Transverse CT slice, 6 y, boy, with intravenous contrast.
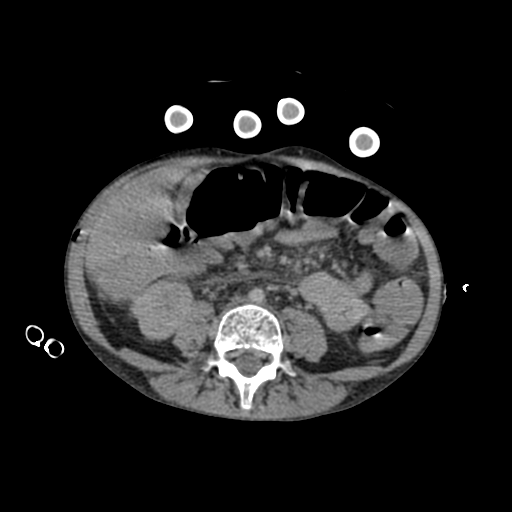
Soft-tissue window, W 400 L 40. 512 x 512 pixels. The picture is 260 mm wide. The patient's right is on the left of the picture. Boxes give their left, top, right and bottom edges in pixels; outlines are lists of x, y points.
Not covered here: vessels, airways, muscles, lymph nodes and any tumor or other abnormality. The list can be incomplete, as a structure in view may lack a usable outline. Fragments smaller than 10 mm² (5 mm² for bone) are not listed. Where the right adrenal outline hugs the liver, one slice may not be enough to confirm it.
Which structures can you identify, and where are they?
| Label | Position |
|---|---|
| Liver | outline (169, 165) (186, 166) (190, 169) (167, 187) (168, 212) (163, 221) (131, 251) (87, 269) (85, 258) (88, 240) (98, 216) (108, 202) (132, 178) |
| Large intestine | outline (253, 158) (354, 178) (386, 195) (393, 203) (392, 208) (383, 220) (373, 226) (352, 227) (347, 223) (337, 224) (322, 219) (303, 219) (293, 223) (286, 219) (246, 245) (218, 248) (209, 243) (199, 243) (189, 248) (169, 271) (119, 304) (98, 295) (91, 280) (92, 272) (131, 254) (171, 218) (172, 193) (184, 177) (210, 166); left=357, top=317, right=407, bottom=354 |
| Right kidney | outline (160, 281) (173, 281) (183, 284) (191, 292) (192, 298) (183, 319) (175, 330) (166, 337) (155, 339) (145, 334) (132, 311) (132, 306) (142, 291) |
| Small intestine | outline (203, 244) (211, 246) (222, 254) (224, 260) (221, 263) (216, 264) (208, 263) (208, 269) (205, 272) (183, 281) (165, 277) (175, 268) (183, 256) (189, 250); left=274, top=221, right=339, bottom=246; outline (320, 270) (343, 283) (350, 282) (362, 272) (369, 272) (374, 279) (373, 285) (360, 298) (372, 309) (374, 293) (389, 280) (406, 275) (421, 293) (420, 316) (414, 326) (407, 329) (387, 315) (371, 314) (348, 331) (336, 332) (327, 325) (318, 308) (307, 301) (298, 288) (304, 279); outline (394, 210) (398, 210) (404, 216) (417, 240) (419, 248) (418, 257) (401, 271) (397, 271) (382, 259) (374, 251) (370, 242) (359, 243) (357, 240) (362, 229) (376, 228) (385, 221) |
| Skeleton | outline (247, 305) (266, 310) (275, 318) (279, 325) (282, 343) (281, 359) (285, 358) (291, 363) (295, 375) (285, 373) (283, 367) (278, 365) (275, 376) (263, 381) (255, 389) (249, 402) (250, 406) (245, 408) (242, 406) (236, 382) (229, 376) (221, 376) (217, 365) (213, 365) (207, 371) (204, 367) (208, 360) (220, 359) (215, 342) (223, 317) (231, 310) with a hole (242, 346) (269, 352) (273, 357) (272, 362) (262, 367) (254, 376) (244, 376) (223, 358) (225, 351) |
| Outer skin contour | outline (182, 145) (240, 148) (251, 158) (287, 146) (303, 146) (327, 156) (352, 174) (358, 174) (400, 198) (429, 232) (445, 279) (445, 298) (437, 327) (428, 346) (413, 365) (361, 403) (326, 415) (294, 421) (235, 420) (173, 407) (144, 395) (107, 368) (79, 335) (68, 309) (64, 288) (68, 246) (83, 211) (110, 181) (132, 166) |